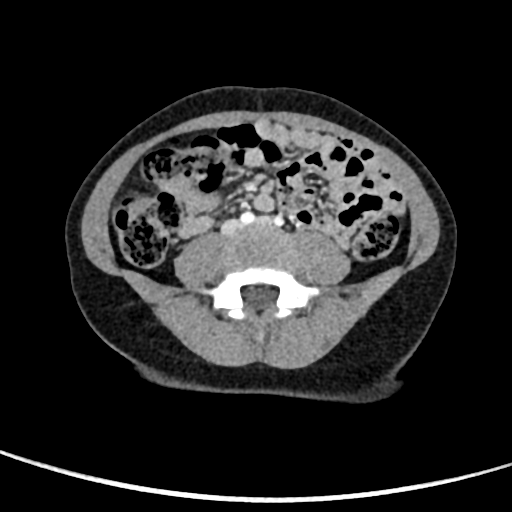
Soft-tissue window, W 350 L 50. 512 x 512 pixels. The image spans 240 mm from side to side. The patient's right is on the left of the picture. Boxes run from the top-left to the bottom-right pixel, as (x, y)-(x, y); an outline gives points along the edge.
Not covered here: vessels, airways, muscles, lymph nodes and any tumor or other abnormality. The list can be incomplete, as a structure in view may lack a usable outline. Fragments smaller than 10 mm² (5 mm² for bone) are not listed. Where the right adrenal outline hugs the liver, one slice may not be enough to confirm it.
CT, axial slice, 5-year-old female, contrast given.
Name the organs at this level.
Small bowel and large bowel.
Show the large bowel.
Outline (160, 188) (179, 198) (184, 207) (184, 218) (179, 231) (170, 237) (170, 246) (163, 262) (153, 269) (143, 269) (130, 263) (120, 254) (112, 229) (111, 212) (120, 196) (126, 192); outline (201, 133) (216, 136) (226, 149) (226, 153) (221, 159) (206, 164) (206, 173) (201, 179) (195, 180) (183, 173) (158, 181) (146, 181) (141, 176) (138, 162) (146, 151) (174, 138) (192, 137); (351, 212)-(400, 262).
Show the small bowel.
Outline (257, 119) (273, 120) (304, 130) (342, 134) (365, 144) (380, 157) (400, 185) (408, 203) (405, 213) (400, 215) (393, 209) (373, 213) (357, 228) (346, 251) (332, 236) (299, 222) (289, 213) (255, 209) (253, 200) (259, 187) (254, 176) (256, 169) (237, 166) (230, 169) (225, 177) (219, 221) (202, 233) (181, 239) (179, 236) (188, 209) (176, 192) (159, 183) (178, 176) (195, 182) (203, 181) (208, 176) (208, 164) (221, 162) (229, 153) (227, 145) (216, 132) (217, 128).
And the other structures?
Bone: outline (250, 268) (267, 268) (285, 272) (291, 275) (300, 285) (307, 288) (315, 288) (317, 293) (309, 295) (304, 305) (289, 308) (290, 312) (287, 315) (278, 316) (277, 314) (280, 309) (277, 305) (277, 300) (280, 288) (272, 283) (257, 281) (243, 284) (239, 288) (242, 301) (240, 309) (243, 314) (241, 318) (229, 315) (230, 310) (228, 308) (215, 307) (215, 298) (211, 292) (229, 274) (243, 272)
Body surface (skin): outline (219, 86) (292, 87) (339, 100) (405, 144) (443, 191) (453, 213) (457, 235) (451, 281) (433, 323) (406, 371) (384, 393) (359, 401) (331, 402) (171, 388) (127, 365) (100, 339) (83, 316) (72, 290) (65, 246) (66, 219) (80, 185) (99, 159) (140, 122) (184, 96)